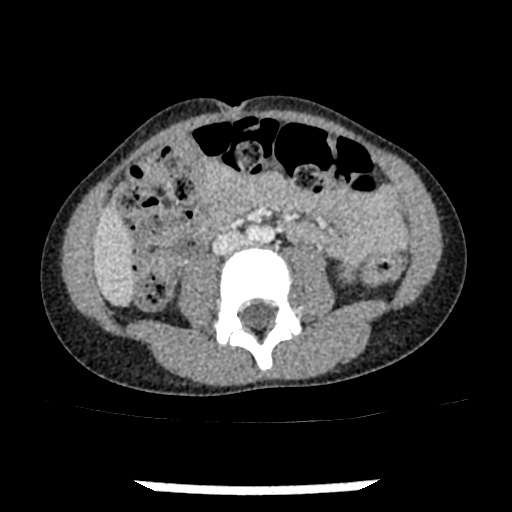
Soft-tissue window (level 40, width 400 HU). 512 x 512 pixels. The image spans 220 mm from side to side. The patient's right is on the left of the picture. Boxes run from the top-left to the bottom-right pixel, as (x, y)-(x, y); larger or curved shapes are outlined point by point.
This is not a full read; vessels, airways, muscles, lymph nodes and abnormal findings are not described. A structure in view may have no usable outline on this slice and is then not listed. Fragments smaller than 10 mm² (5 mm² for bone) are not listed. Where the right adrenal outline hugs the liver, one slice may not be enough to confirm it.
Transverse CT slice, female aged 5, with intravenous contrast.
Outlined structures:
Liver: outline (110, 205) (115, 208) (125, 232) (134, 284) (132, 299) (122, 306) (115, 305) (106, 299) (98, 286) (94, 269) (96, 233) (102, 213); 5.5 cm²
Large intestine: outline (164, 144) (181, 156) (196, 185) (207, 245) (204, 253) (186, 262) (168, 304) (160, 310) (147, 311) (134, 302) (136, 278) (130, 243) (120, 212) (111, 197) (123, 171); outline (243, 115) (306, 123) (360, 142) (373, 162) (376, 188) (361, 191) (334, 185) (321, 192) (304, 191) (278, 171) (243, 173) (206, 157) (190, 135) (193, 129); (358, 249)-(409, 287); 39.2 cm²
Small intestine: outline (185, 132) (205, 158) (243, 175) (276, 172) (291, 186) (305, 193) (321, 194) (336, 186) (369, 193) (383, 183) (389, 183) (403, 203) (409, 245) (367, 255) (355, 265) (336, 258) (317, 245) (293, 244) (288, 239) (284, 227) (293, 221) (310, 222) (333, 236) (334, 229) (324, 217) (269, 206) (239, 215) (226, 231) (210, 239) (196, 180) (183, 156) (167, 143); 22.1 cm²
Left kidney: (338, 263)-(356, 284)
Bones: outline (251, 248) (270, 250) (284, 262) (289, 277) (287, 302) (300, 327) (298, 333) (279, 341) (272, 348) (271, 365) (266, 369) (259, 366) (249, 350) (229, 342) (220, 343) (216, 333) (224, 267) (234, 254) with a hole (254, 297) (270, 299) (279, 307) (276, 324) (261, 345) (241, 328) (236, 314) (245, 301)
Skin surface: outline (267, 96) (300, 98) (328, 108) (402, 148) (431, 173) (451, 202) (465, 241) (465, 275) (450, 313) (427, 341) (405, 357) (370, 373) (322, 385) (272, 387) (212, 396) (167, 395) (119, 385) (92, 372) (62, 344) (48, 319) (42, 298) (42, 253) (61, 206) (96, 166) (160, 111) (192, 99) (236, 104)